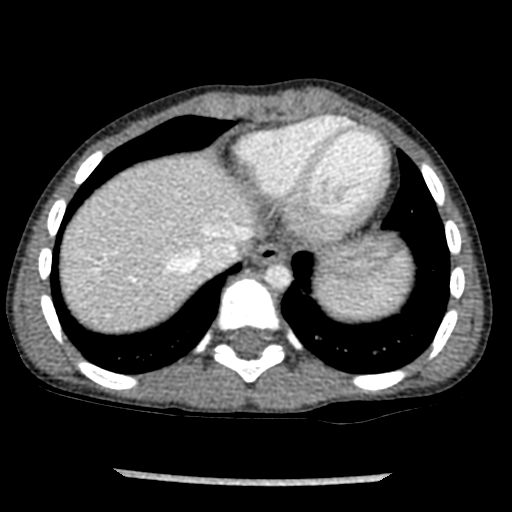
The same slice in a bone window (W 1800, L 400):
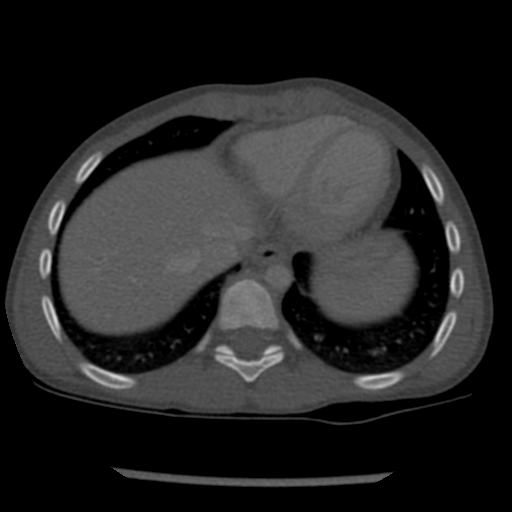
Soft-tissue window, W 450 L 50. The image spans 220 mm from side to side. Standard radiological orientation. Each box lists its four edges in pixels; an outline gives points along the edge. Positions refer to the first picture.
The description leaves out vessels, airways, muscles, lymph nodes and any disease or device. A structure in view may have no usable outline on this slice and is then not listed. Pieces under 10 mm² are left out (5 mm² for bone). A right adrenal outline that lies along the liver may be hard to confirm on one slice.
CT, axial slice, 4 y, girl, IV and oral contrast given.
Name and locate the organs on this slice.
Right lung at outline (54, 264) (59, 292) (69, 314) (85, 330) (105, 336) (128, 336) (158, 328) (208, 282) (220, 275) (223, 282) (215, 316) (193, 347) (160, 367) (127, 373) (92, 362) (67, 335) (52, 295); outline (180, 116) (227, 120) (231, 125) (203, 147) (165, 153) (124, 167) (97, 186) (64, 221) (66, 210) (75, 194) (108, 154) (155, 127). Liver: outline (190, 153) (215, 157) (253, 204) (257, 230) (250, 250) (201, 282) (175, 311) (157, 323) (119, 334) (86, 327) (68, 308) (60, 281) (60, 249) (70, 220) (94, 192) (127, 168). Spinal canal: left=235, top=330, right=262, bottom=356. Heart: outline (325, 114) (352, 118) (377, 133) (387, 150) (388, 175) (383, 191) (367, 217) (337, 239) (320, 244) (299, 239) (286, 229) (246, 173) (236, 156) (236, 149) (247, 134) (282, 128). The esophagus is at left=250, top=243, right=290, bottom=265. The left lung is at outline (399, 152) (419, 171) (443, 227) (449, 256) (447, 301) (432, 339) (411, 360) (385, 371) (346, 371) (326, 362) (303, 343) (282, 313) (282, 300) (295, 280) (292, 259) (297, 253) (305, 252) (309, 254) (311, 264) (308, 287) (301, 293) (309, 297) (329, 320) (360, 327) (384, 322) (402, 313) (418, 284) (419, 267) (402, 232) (384, 226) (400, 189). The spleen is at outline (403, 250) (411, 255) (413, 275) (409, 291) (395, 311) (377, 319) (352, 323) (336, 319) (319, 302) (316, 293) (319, 276) (342, 280) (367, 276) (379, 270). Stomach: outline (389, 240) (395, 240) (399, 244) (400, 250) (373, 272) (359, 278) (342, 278) (331, 271) (331, 268) (346, 262) (362, 250) (380, 242). Skeleton at left=38, top=248, right=51, bottom=278; left=41, top=295, right=61, bottom=341; left=47, top=200, right=65, bottom=235; left=75, top=152, right=102, bottom=183; outline (84, 362) (108, 372) (129, 377) (135, 383) (131, 387) (125, 389) (115, 389) (103, 386) (91, 379) (82, 371) (79, 365); outline (221, 345) (229, 347) (237, 358) (246, 361) (258, 360) (262, 356) (264, 350) (271, 345) (280, 346) (283, 352) (283, 357) (279, 362) (265, 369) (254, 380) (246, 381) (235, 370) (224, 365) (215, 358) (215, 349) (216, 347); left=219, top=278, right=278, bottom=329; left=354, top=371, right=402, bottom=390; left=422, top=164, right=444, bottom=204; outline (451, 311) (454, 311) (457, 316) (455, 325) (442, 348) (434, 356) (431, 357) (430, 354) (434, 348) (433, 343) (436, 334) (445, 316); left=445, top=221, right=461, bottom=252; left=450, top=268, right=464, bottom=297. The outer skin contour is at outline (302, 78) (345, 84) (384, 103) (429, 142) (455, 179) (479, 236) (492, 304) (487, 342) (470, 372) (453, 386) (432, 395) (345, 402) (298, 413) (190, 413) (137, 407) (70, 393) (37, 377) (25, 363) (16, 344) (4, 306) (4, 291) (29, 216) (67, 159) (106, 125) (170, 94) (205, 85) (263, 84).